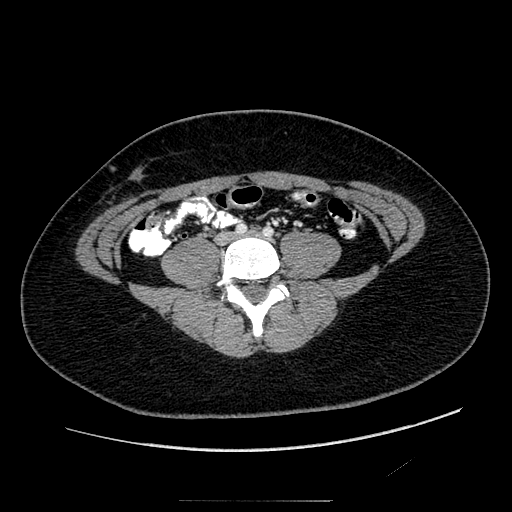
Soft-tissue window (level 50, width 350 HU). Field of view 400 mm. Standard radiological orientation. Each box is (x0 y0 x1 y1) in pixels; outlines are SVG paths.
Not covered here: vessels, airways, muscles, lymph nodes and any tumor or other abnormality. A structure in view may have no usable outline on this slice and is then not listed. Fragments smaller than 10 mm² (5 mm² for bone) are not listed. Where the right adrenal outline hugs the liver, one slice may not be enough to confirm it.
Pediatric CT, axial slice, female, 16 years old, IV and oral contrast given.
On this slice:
- Small intestine: outline M195 196L206 198L217 209L232 214L241 221L222 229H216L209 224L202 223L194 215L190 214L172 233L167 235L164 232V222L167 217L184 199Z
- Large intestine: (129 209 171 257); (214 184 263 211); (291 189 319 207); outline M332 197L340 198L357 211L361 216L360 222L355 227V236L352 239L349 240L340 237L338 231L340 226L330 216L326 209V202Z
- Bones: (218 237 279 284); outline M279 284L283 285L287 289L289 294H285L282 299L274 302L268 308L262 320V332L260 335L256 336L253 333L252 321L245 310L239 304L230 301L227 298V289L230 286H233L241 292L242 295L253 306H256L261 304L269 295L270 290L276 288Z
- Skin surface: outline M229 110H289L353 126L406 154L455 199L475 228L489 266V298L483 324L475 341L456 362L412 389L356 407L269 417L195 420L147 417L120 409L67 381L40 359L24 331L20 289L28 258L54 214L98 169L140 136L175 120Z